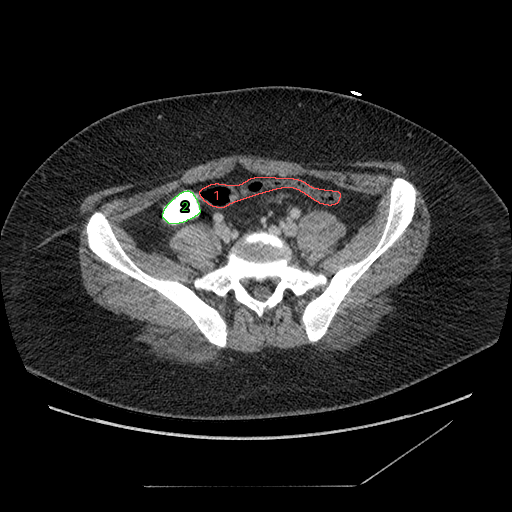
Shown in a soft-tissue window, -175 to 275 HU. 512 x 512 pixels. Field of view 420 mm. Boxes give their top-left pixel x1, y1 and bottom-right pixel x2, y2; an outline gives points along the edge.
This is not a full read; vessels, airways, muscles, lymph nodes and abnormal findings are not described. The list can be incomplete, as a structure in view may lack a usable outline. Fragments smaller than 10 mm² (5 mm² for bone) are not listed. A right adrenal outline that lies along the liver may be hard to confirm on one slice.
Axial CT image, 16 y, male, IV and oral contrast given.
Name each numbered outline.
1: large intestine
2: small intestine
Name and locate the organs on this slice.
- Small intestine: x1=162 y1=190 x2=200 y2=223
- Large intestine: outline [254, 177, 298, 179, 314, 188, 338, 191, 340, 197, 337, 203, 328, 205, 319, 203, 298, 189, 282, 187, 235, 201, 224, 207, 216, 207, 204, 201, 199, 194, 202, 188, 210, 184, 238, 185]
- Bones: outline [97, 213, 106, 219, 121, 248, 140, 270, 159, 280, 178, 282, 217, 312, 225, 325, 225, 343, 223, 345, 210, 341, 195, 322, 170, 299, 108, 263, 90, 247, 87, 225, 91, 217]; outline [233, 254, 257, 264, 284, 260, 290, 267, 316, 276, 323, 276, 325, 282, 310, 287, 300, 294, 296, 294, 287, 287, 275, 305, 266, 306, 259, 314, 239, 301, 233, 289, 219, 295, 210, 289, 195, 285, 195, 282, 205, 275, 224, 267] with a hole [246, 277, 259, 280, 266, 277, 278, 277, 280, 281, 274, 292, 262, 302, 251, 297, 241, 285, 240, 280]; x1=248 y1=233 x2=281 y2=246; outline [398, 178, 408, 182, 415, 191, 411, 219, 393, 243, 351, 286, 325, 332, 318, 339, 311, 340, 303, 320, 306, 307, 324, 292, 340, 269, 362, 261, 375, 249, 384, 233, 390, 210, 392, 186]
- Skin surface: outline [259, 86, 297, 86, 355, 96, 439, 136, 480, 172, 503, 202, 510, 222, 510, 291, 494, 342, 469, 359, 377, 401, 330, 413, 260, 421, 182, 421, 141, 415, 99, 403, 33, 374, 26, 366, 12, 332, 2, 295, 0, 272, 1, 227, 26, 181, 68, 139, 113, 112, 161, 98]